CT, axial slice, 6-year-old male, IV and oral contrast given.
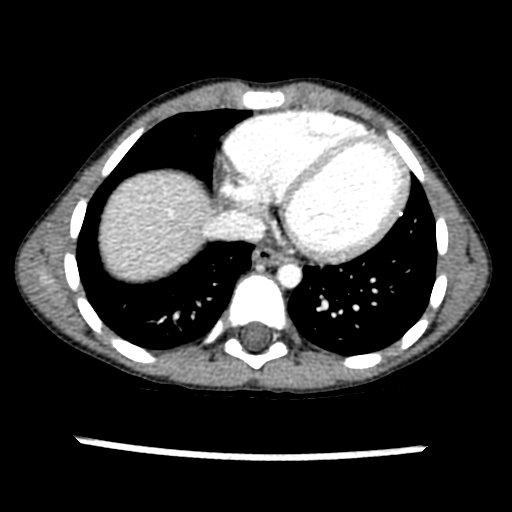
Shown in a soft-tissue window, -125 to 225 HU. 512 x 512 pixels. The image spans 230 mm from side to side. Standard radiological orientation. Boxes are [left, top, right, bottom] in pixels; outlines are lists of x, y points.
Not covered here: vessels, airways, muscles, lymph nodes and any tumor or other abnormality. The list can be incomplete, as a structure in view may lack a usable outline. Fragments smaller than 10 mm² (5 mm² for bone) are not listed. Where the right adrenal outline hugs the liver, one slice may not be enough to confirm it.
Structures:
- Right lung: outline 218,109 245,110 249,115 219,137 209,178 206,181 190,171 170,166 138,171 124,178 110,192 99,215 97,250 102,269 109,277 130,285 167,278 214,242 250,244 253,247 250,265 235,280 219,317 201,336 167,348 138,345 109,327 87,297 76,258 86,210 98,188 134,144 154,126 177,114
- Liver: outline 153,170 174,171 197,181 209,202 210,214 203,225 201,243 179,265 151,279 125,280 108,269 102,255 102,216 110,197 123,182
- Heart: outline 285,109 324,110 363,122 380,133 405,164 408,187 399,215 382,237 349,259 318,261 263,241 238,221 224,196 218,155 225,134 248,118
- Vertebral canal: [241, 323, 270, 350]
- Esophagus: [253, 247, 282, 265]
- Left lung: outline 414,178 423,189 435,224 435,275 425,309 400,337 380,349 346,355 311,342 301,334 288,312 288,300 302,281 304,268 339,265 374,247 403,214
- Bone: [64, 254, 79, 289]; [70, 200, 85, 237]; [78, 298, 100, 332]; outline 141,128 142,131 139,136 114,167 104,175 102,173 102,170 111,155 124,140; outline 115,339 128,342 141,348 154,359 153,361 140,362 127,357 118,351 113,345 112,341; [207, 322, 221, 341]; outline 231,339 237,341 241,347 241,350 246,354 250,355 255,356 265,354 269,351 270,347 276,343 283,344 286,352 279,357 264,362 258,368 254,368 241,358 234,356 226,351 225,345; [230, 276, 284, 328]; [243, 92, 284, 108]; [344, 354, 380, 368]; outline 388,131 392,132 399,137 409,148 421,167 424,175 422,180 414,173 402,158 389,138; [402, 319, 427, 348]; [430, 275, 446, 307]; [436, 218, 448, 254]
- Body surface (skin): outline 214,77 258,81 298,77 334,80 373,97 413,130 474,219 491,259 487,290 453,335 417,361 356,387 313,394 200,391 155,383 120,371 67,344 33,314 18,290 14,268 19,246 35,221 98,145 138,108 176,87